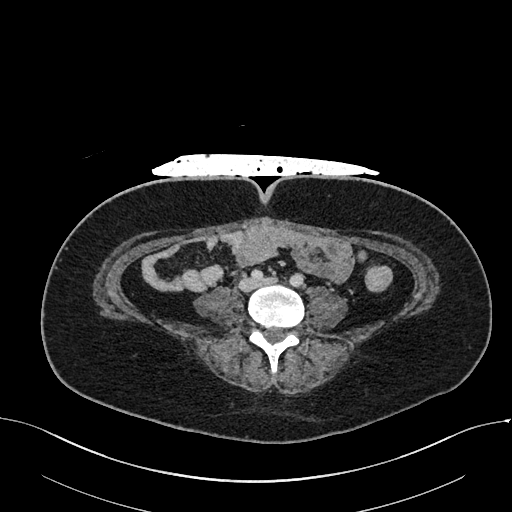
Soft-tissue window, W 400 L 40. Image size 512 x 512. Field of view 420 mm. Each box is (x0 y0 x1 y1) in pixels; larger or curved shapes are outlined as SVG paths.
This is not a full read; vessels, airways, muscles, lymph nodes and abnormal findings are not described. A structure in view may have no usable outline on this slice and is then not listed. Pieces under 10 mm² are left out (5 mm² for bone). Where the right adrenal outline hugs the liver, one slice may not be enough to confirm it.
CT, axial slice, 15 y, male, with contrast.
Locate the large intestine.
Outline M372 260H376L381 264L389 267L393 272L391 283L387 288L379 293L370 290L365 284V276L368 271L367 264Z.
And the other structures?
- Small intestine: outline M257 224L278 225L309 235L349 241L354 261L351 274L341 283L308 274L293 260L291 248L285 246H279V253L273 257L241 267L228 243L217 240L209 249L206 242L200 240L184 243L170 257L157 259L153 270L161 280L170 281L188 270L220 264L223 274L210 289L163 292L151 287L142 275V259L173 244Z; (356 249 368 263)
- Skeleton: outline M268 286H280L286 288L293 291L300 298L303 306V316L295 325L266 326L256 321L250 315L248 310L250 298L260 288Z; outline M255 331L259 332L264 339L271 345L283 341L291 334L298 339V342L296 344L288 346L279 354L277 359V368L275 371H272L270 359L266 352L250 339L251 334Z
- Outer skin contour: outline M202 152L288 155L355 163L380 172L376 176L363 174V177L375 178L406 190L444 212L473 247L491 296L489 340L473 370L450 391L404 411L352 431L286 445L222 439L176 429L90 401L67 387L50 366L40 329L44 289L62 244L74 227L105 200L124 190L164 179L151 173L153 167L181 154Z